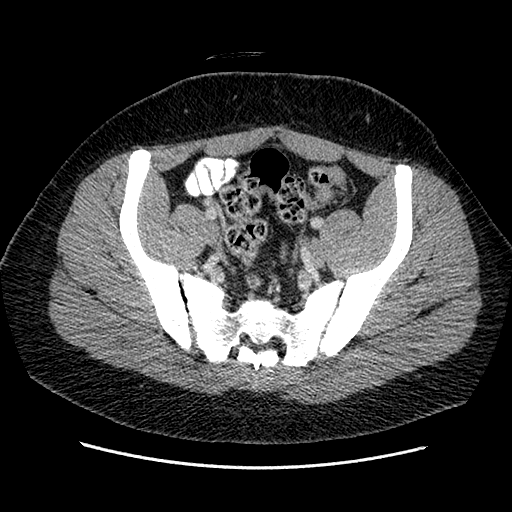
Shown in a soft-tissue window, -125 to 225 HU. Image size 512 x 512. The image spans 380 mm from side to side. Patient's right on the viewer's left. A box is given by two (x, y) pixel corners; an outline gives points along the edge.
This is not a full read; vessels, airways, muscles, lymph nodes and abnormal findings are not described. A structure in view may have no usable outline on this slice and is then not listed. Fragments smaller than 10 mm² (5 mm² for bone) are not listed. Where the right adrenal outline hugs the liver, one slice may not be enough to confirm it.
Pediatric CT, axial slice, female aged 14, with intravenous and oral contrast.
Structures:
[{"structure": "small bowel", "location": ["outline (225, 157) (233, 158) (241, 164) (239, 171) (232, 179) (207, 195) (189, 195) (186, 192) (184, 187) (184, 178) (198, 161) (204, 158) (216, 159)"]},
{"structure": "large bowel", "location": ["outline (265, 147) (283, 151) (292, 172) (302, 180) (308, 167) (322, 164) (337, 164) (351, 176) (338, 196) (298, 220) (284, 219) (275, 205) (264, 199) (260, 210) (269, 221) (269, 232) (252, 261) (243, 265) (225, 244) (228, 222) (219, 193) (237, 181) (253, 155)"]},
{"structure": "bone", "location": ["outline (140, 149) (150, 154) (150, 166) (136, 212) (142, 249) (150, 259) (172, 265) (179, 275) (187, 273) (215, 285) (223, 294) (221, 306) (229, 314) (237, 312) (246, 302) (257, 300) (267, 301) (275, 310) (295, 316) (305, 308) (307, 299) (316, 290) (337, 280) (345, 286) (351, 273) (361, 273) (378, 266) (387, 256) (395, 237) (397, 202) (394, 176) (396, 166) (400, 164) (411, 170) (412, 238) (409, 248) (388, 278) (390, 280) (381, 288) (374, 300) (376, 303) (358, 332) (334, 354) (328, 356) (318, 346) (316, 354) (305, 365) (287, 365) (283, 362) (287, 344) (281, 337) (274, 334) (266, 341) (257, 337) (254, 341) (242, 331) (224, 360) (211, 361) (198, 346) (183, 280) (179, 278) (177, 281) (190, 332) (191, 343) (187, 349) (162, 327) (145, 281) (121, 236) (119, 218) (128, 178) (128, 161) (132, 153)", "outline (243, 346) (250, 349) (256, 355) (264, 351) (275, 351) (278, 360) (272, 366) (265, 366) (260, 363) (258, 368) (256, 369) (252, 363) (238, 360) (239, 351)"]},
{"structure": "body surface (skin)", "location": ["outline (221, 71) (290, 72) (349, 78) (398, 101) (431, 130) (446, 156) (511, 243) (510, 293) (499, 332) (479, 379) (461, 404) (399, 427) (348, 439) (293, 445) (206, 443) (126, 427) (67, 401) (42, 386) (30, 374) (14, 338) (1, 293) (0, 257) (17, 227) (63, 162) (106, 120) (174, 82)"]}]